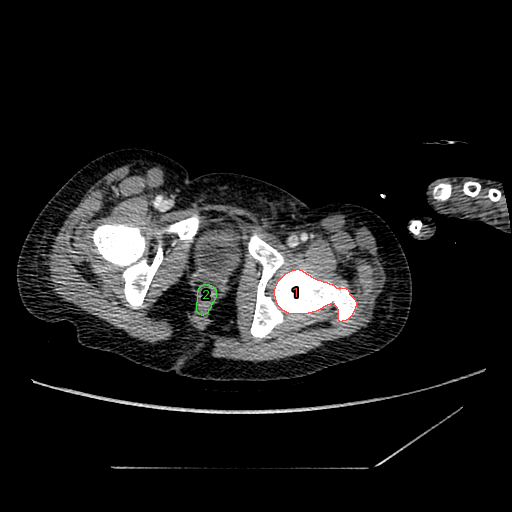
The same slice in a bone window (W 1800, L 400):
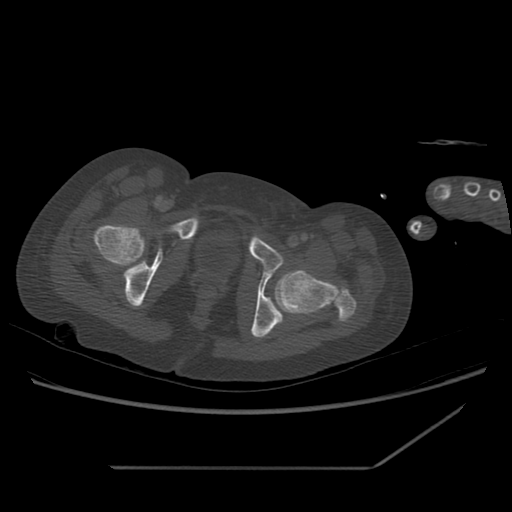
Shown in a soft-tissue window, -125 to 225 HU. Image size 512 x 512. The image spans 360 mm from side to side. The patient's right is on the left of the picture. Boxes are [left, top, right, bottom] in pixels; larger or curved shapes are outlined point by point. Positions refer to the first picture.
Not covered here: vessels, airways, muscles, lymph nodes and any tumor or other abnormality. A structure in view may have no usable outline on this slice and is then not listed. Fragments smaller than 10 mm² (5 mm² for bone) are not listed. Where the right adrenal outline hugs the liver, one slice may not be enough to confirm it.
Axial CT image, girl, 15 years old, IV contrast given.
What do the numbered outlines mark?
1: upper left femur
2: rectum
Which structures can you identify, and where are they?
Upper right femur: [94, 225, 144, 264]. The bladder is at [195, 231, 237, 277]. Rectum: [196, 284, 216, 315]. Upper left femur: outline 295,269 302,270 312,277 332,284 337,288 348,289 356,301 352,315 346,320 339,321 338,310 333,303 308,313 288,313 282,310 276,303 274,288 277,281 285,273. Remaining bones at outline 158,248 161,248 162,252 161,262 148,286 141,305 133,306 126,299 124,292 125,279 123,273 128,268 139,263 142,260 145,260 145,262 150,266 156,256; outline 192,217 195,217 197,219 198,224 195,233 190,239 181,239 177,232 164,232 161,234 160,238 157,236 156,230 160,230 162,228 171,226 182,220; outline 253,236 258,237 273,248 283,259 283,263 267,281 263,291 264,295 269,297 274,305 281,310 282,321 276,324 262,337 254,336 250,330 255,313 257,286 262,278 264,270 262,263 256,259 248,249 250,240; [411, 221, 421, 233]; [434, 184, 450, 199]; [464, 182, 480, 196]; [488, 189, 500, 201]. Body surface (skin): outline 130,148 162,154 194,176 218,172 240,174 276,186 309,206 346,203 376,214 399,240 411,279 409,312 399,333 385,346 365,357 305,377 281,381 204,381 147,369 113,353 91,349 83,345 68,326 32,314 20,297 16,270 22,246 33,223 52,197 84,166 110,152; [406, 215, 437, 241]; outline 452,176 469,176 495,182 503,194 510,224 505,228 499,228 480,221 437,218 428,203 428,190 435,181.